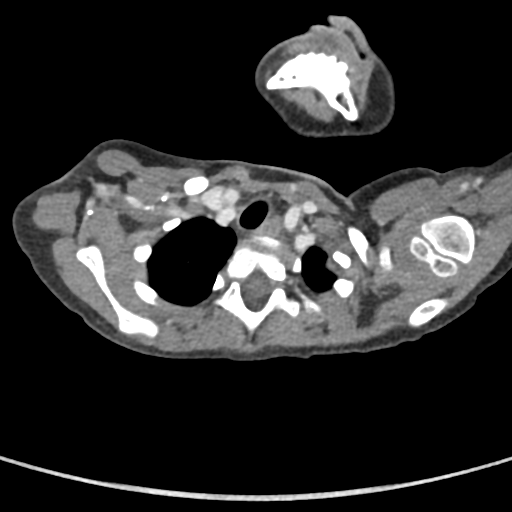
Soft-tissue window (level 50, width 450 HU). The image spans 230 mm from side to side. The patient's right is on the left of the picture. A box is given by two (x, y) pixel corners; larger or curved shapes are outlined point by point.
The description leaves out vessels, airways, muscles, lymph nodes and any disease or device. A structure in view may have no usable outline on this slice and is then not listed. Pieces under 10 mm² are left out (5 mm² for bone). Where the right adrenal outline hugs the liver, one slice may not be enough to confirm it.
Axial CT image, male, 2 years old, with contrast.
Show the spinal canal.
Outline (256, 272) (260, 272) (269, 280) (271, 285) (270, 297) (262, 306) (258, 308) (249, 308) (244, 304) (242, 300) (241, 286) (250, 275).
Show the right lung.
Outline (199, 217) (232, 230) (235, 245) (215, 275) (211, 290) (203, 299) (191, 305) (174, 303) (162, 297) (151, 285) (148, 261) (162, 238) (182, 223).
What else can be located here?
- Esophagus: (258, 216)-(282, 236)
- Left lung: outline (311, 248) (317, 248) (324, 253) (325, 260) (323, 266) (334, 277) (331, 284) (327, 288) (322, 290) (312, 288) (306, 282) (302, 273) (302, 260) (304, 255)
- Bones: outline (88, 247) (96, 248) (101, 255) (103, 263) (103, 273) (108, 294) (99, 285) (89, 268) (78, 257) (78, 253) (82, 249); outline (110, 297) (124, 309) (153, 323) (156, 328) (155, 333) (152, 335) (148, 335) (143, 333) (129, 333) (124, 331) (120, 327) (118, 316); (134, 246)-(150, 260); (135, 282)-(155, 302); (165, 220)-(177, 228); (185, 177)-(207, 194); (214, 277)-(221, 287); outline (234, 282) (236, 282) (239, 287) (239, 292) (244, 305) (251, 311) (256, 312) (262, 310) (267, 304) (272, 293) (278, 289) (281, 290) (290, 301) (294, 302) (297, 305) (298, 310) (295, 314) (291, 314) (281, 308) (274, 308) (258, 324) (250, 327) (236, 315) (223, 307) (220, 303) (221, 298); outline (243, 248) (247, 248) (263, 254) (269, 254) (275, 257) (284, 268) (284, 276) (281, 279) (274, 279) (270, 277) (261, 268) (256, 267) (245, 276) (235, 279) (229, 273) (228, 269) (234, 255) (237, 251); (262, 237)-(275, 246); outline (308, 53) (328, 55) (345, 64) (349, 91) (356, 109) (355, 117) (347, 118) (334, 108) (319, 90) (313, 87) (271, 88) (268, 85) (269, 80) (284, 64) (301, 54); (334, 253)-(349, 266); (335, 280)-(352, 295); (349, 229)-(367, 257); (380, 251)-(389, 266); outline (430, 300) (441, 301) (443, 304) (441, 309) (426, 321) (419, 324) (413, 323) (411, 321) (412, 313) (419, 306); outline (445, 216) (461, 218) (471, 227) (473, 232) (473, 247) (471, 256) (467, 261) (438, 259) (433, 263) (429, 263) (419, 257) (412, 249) (412, 242) (422, 235) (423, 226) (431, 220)
- Skin surface: outline (113, 140) (136, 142) (187, 157) (292, 168) (340, 189) (358, 187) (397, 170) (446, 170) (482, 164) (510, 154) (510, 274) (494, 283) (465, 312) (446, 325) (412, 341) (375, 351) (242, 361) (157, 357) (128, 349) (95, 331) (48, 289) (20, 247) (13, 225) (16, 209) (24, 198) (60, 176) (95, 147); outline (329, 23) (348, 27) (390, 74) (394, 87) (393, 111) (387, 123) (373, 133) (331, 138) (301, 135) (278, 117) (258, 89) (256, 71) (272, 47)